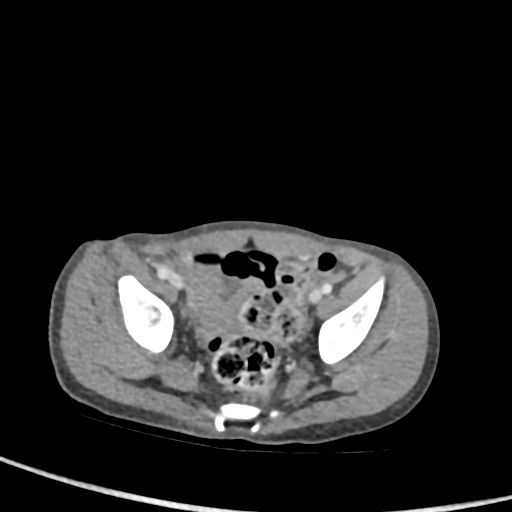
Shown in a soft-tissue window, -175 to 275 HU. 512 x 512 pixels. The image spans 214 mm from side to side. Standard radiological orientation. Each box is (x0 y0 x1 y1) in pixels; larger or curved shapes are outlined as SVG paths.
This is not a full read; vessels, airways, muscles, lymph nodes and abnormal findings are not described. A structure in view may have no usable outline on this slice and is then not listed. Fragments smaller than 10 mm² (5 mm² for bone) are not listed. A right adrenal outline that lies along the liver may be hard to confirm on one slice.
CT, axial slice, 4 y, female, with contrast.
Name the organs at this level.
Small bowel and large bowel.
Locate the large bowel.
At (187 252 221 267); outline M326 249L337 254L339 266L307 294V324L303 333L283 349L270 393L247 394L218 383L210 369L212 356L205 348L208 337L216 332L239 334L242 331L238 320L241 306L251 294L277 285L276 269L282 260H311Z.
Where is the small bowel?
Outline M246 247L257 248L282 258L274 271L276 284L257 289L244 299L236 313L240 326L238 332L214 331L200 345L188 315L184 270L187 267L215 268L225 252Z.
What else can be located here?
- Bone: outline M126 275L133 276L160 299L172 314L173 328L171 337L167 345L159 352H153L139 344L128 332L125 325L119 299L118 281Z; outline M232 403L252 406L257 408L259 411L256 415L250 418L226 417L222 422L224 428L220 431L215 426V418L216 416L222 413V406Z; (252 424 258 431); outline M381 278H383L381 301L365 337L340 360L331 364L325 362L319 353L318 343L322 325L332 316L350 306Z
- Body surface (skin): outline M228 220L279 223L324 236L372 244L398 255L417 272L435 305L439 349L427 389L406 414L382 428L330 443L258 445L196 438L117 419L79 403L63 389L51 361L48 317L54 286L73 253L84 244L103 238Z